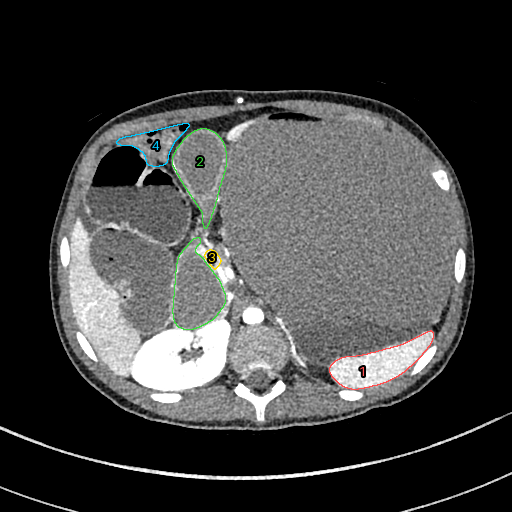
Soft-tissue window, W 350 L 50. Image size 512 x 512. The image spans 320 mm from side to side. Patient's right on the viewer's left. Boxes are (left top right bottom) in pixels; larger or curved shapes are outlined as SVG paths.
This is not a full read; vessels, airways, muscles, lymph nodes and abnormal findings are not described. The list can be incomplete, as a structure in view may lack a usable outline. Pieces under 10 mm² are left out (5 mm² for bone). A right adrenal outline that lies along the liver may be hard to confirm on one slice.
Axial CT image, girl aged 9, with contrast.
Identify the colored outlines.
1: spleen
2: duodenum
3: pancreas
4: large bowel
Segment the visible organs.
- Liver: outline M78 219L88 235L87 256L90 264L101 281L117 292L119 312L139 337L129 374L125 376L117 374L102 361L74 316L70 289V256L72 230Z; outline M248 121H252L239 138L230 140L226 137L227 132L232 128Z
- Small bowel: outline M116 147L133 148L141 154L148 168L165 169L186 196L191 209L189 229L172 249L171 321L163 330L152 334L142 333L126 320L119 292L104 282L89 255L94 226L83 201L84 192L97 162Z
- Large bowel: outline M182 123H188L189 126L174 142L169 152L167 162L163 165H148L146 163L145 156L137 148L131 145H120L116 143L119 138L125 136L148 132Z
- Right kidney: outline M217 320L229 324V335L225 363L215 378L184 389L160 390L142 385L133 377L131 368L134 358L149 339L172 329L196 332Z
- Duodenum: outline M200 128L215 132L223 141L226 151L225 171L206 228L202 223L201 211L172 165V156L182 140Z; outline M196 237L200 238V243L195 251L219 279L225 293V303L212 320L193 329H183L176 325L172 313L176 263L182 250Z
- Pancreas: (204 249 221 269)
- Right adrenal: (220 309 228 318)
- Stomach: outline M290 110L384 130L408 142L425 160L451 210L455 245L447 298L430 325L419 333L386 347L315 359L298 348L282 317L256 295L240 273L221 213V188L229 155L254 123L268 115Z
- Vertebral canal: outline M257 369L265 371L268 376V382L263 387H255L250 383V373Z
- Left adrenal: outline M276 317L280 319L292 337L295 351L306 365V368L302 366L294 358L289 338L277 322Z
- Spleen: outline M430 330L433 332V338L422 355L404 372L386 382L351 389L339 384L329 372L330 365L341 357L361 355L396 346Z
- Bone: (60 238 69 266); (76 332 96 360); outline M154 393H176L180 396V398L176 402H160L155 400L151 396Z; outline M280 380L284 384V389L282 392L272 398L265 405L263 411V419H258L256 408L249 400L239 396L235 392V389L238 384H242L251 393L258 397H261L268 394L276 383Z; (250 363 269 367); (339 390 361 400); outline M433 346H435V352L431 359L418 372L412 373L417 361L428 349Z; (433 170 449 189); outline M459 250H461L464 254L465 267L463 275L461 279L458 281L456 279L454 270L455 258Z
- Body surface (skin): outline M198 90H329L373 98L408 116L446 158L459 182L469 214L474 255L473 287L465 326L455 350L441 371L417 393L389 407L324 425L270 433L213 431L175 427L136 417L103 395L76 369L56 328L49 276L52 230L71 169L93 133L110 118L165 96Z